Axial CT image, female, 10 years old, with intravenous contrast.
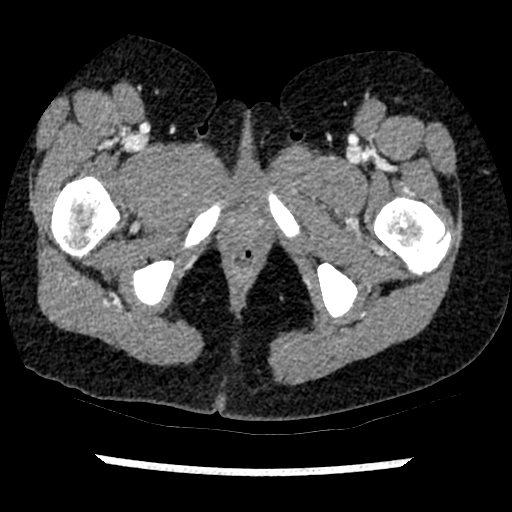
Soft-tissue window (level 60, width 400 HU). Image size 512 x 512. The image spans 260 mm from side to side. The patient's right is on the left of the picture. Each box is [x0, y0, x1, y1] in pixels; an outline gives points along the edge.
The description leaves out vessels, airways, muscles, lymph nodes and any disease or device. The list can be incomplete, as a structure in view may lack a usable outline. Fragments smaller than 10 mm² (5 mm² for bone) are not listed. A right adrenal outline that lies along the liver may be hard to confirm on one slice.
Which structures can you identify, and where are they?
[{"structure": "rectum", "location": ["outline 240,244 250,246 254,254 252,269 246,277 239,277 235,275 231,267 232,252"]},
{"structure": "right proximal femur", "location": ["outline 86,176 93,176 104,186 119,211 120,219 117,227 89,253 82,257 75,257 62,250 55,241 51,232 51,215 61,190 68,183"]},
{"structure": "left proximal femur", "location": ["outline 398,197 410,198 426,204 449,232 450,244 445,257 426,274 411,273 403,260 373,231 373,224 380,209 387,202"]},
{"structure": "other bones", "location": ["outline 161,260 168,260 173,262 174,266 170,278 161,299 157,303 144,303 138,298 135,293 133,274 135,271", "outline 216,204 219,207 219,214 212,229 203,239 193,245 186,247 184,245 185,240 196,218", "outline 270,193 275,195 293,216 298,226 298,232 295,235 290,237 287,236 274,219 270,211 270,203 268,199", "outline 323,263 328,263 343,274 357,289 356,296 349,309 337,317 334,317 330,314 322,299 317,269"]},
{"structure": "skin surface", "location": ["outline 134,36 161,42 184,53 205,71 222,95 243,102 269,100 305,68 339,55 393,50 409,54 425,65 452,93 474,124 489,153 510,211 510,300 484,349 465,367 424,389 359,409 293,421 239,421 162,405 101,400 34,372 20,353 1,300 1,211 26,144 53,100 98,55 120,40"]}]